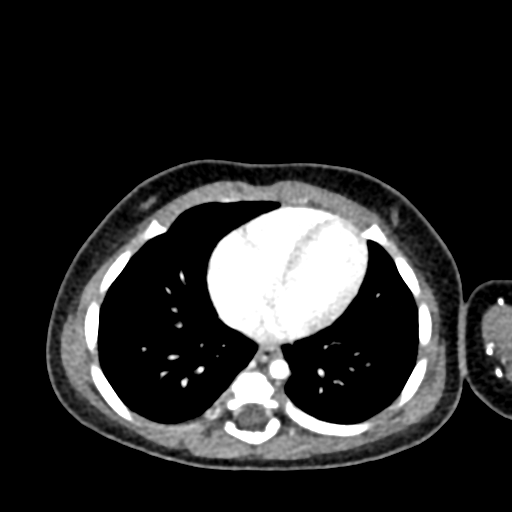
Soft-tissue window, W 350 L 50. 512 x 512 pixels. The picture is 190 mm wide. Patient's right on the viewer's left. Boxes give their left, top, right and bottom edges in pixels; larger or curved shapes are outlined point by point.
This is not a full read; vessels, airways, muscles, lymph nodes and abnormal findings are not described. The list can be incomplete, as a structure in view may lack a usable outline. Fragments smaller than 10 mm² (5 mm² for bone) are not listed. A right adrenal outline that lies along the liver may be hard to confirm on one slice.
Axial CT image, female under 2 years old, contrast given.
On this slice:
Right lung: outline (237, 202) (271, 202) (274, 207) (242, 222) (217, 241) (207, 259) (205, 286) (217, 318) (250, 340) (255, 351) (224, 390) (199, 414) (173, 422) (156, 421) (128, 406) (104, 373) (98, 344) (102, 304) (132, 257) (147, 242) (166, 233) (181, 214) (202, 204)
Right nipple region: left=138, top=193, right=159, bottom=211
Heart: outline (291, 206) (328, 210) (353, 223) (365, 241) (365, 271) (355, 294) (332, 321) (290, 341) (261, 341) (228, 326) (220, 318) (208, 289) (208, 265) (215, 247) (230, 232) (268, 212)
Spinal canal: left=237, top=403, right=267, bottom=431
Esophagus: left=256, top=345, right=282, bottom=369
Left lung: outline (371, 242) (389, 257) (415, 306) (417, 343) (413, 366) (398, 393) (368, 417) (351, 423) (322, 419) (304, 410) (286, 392) (293, 372) (284, 348) (329, 328) (350, 307) (368, 274) with a hole (319, 365) (325, 369) (327, 379) (324, 392) (318, 396) (317, 387) (313, 384) (318, 380) (315, 369)
Left nipple region: left=389, top=200, right=400, bottom=228
Bones: left=84, top=302, right=98, bottom=349; outline (92, 366) (95, 366) (100, 370) (119, 400) (129, 413) (131, 418) (130, 419) (127, 419) (120, 415) (106, 401) (94, 382) (91, 373); outline (127, 251) (129, 251) (130, 254) (124, 266) (109, 285) (103, 291) (101, 291) (100, 286) (105, 274) (111, 265) (123, 253); left=144, top=220, right=165, bottom=238; left=225, top=418, right=279, bottom=443; left=227, top=372, right=277, bottom=409; outline (288, 402) (295, 409) (321, 422) (346, 426) (367, 424) (367, 427) (359, 433) (353, 435) (334, 435) (320, 433) (304, 427) (295, 421) (286, 411) (286, 404); left=363, top=224, right=387, bottom=244; left=396, top=257, right=419, bottom=295; left=399, top=359, right=426, bottom=404; left=419, top=304, right=431, bottom=344
Skin surface: outline (194, 160) (316, 162) (360, 170) (400, 192) (435, 229) (455, 261) (464, 300) (484, 280) (510, 278) (510, 417) (487, 407) (464, 381) (457, 409) (424, 441) (365, 463) (303, 471) (230, 471) (184, 465) (122, 445) (75, 419) (56, 395) (46, 365) (48, 324) (64, 275) (90, 233) (133, 188) (167, 168)